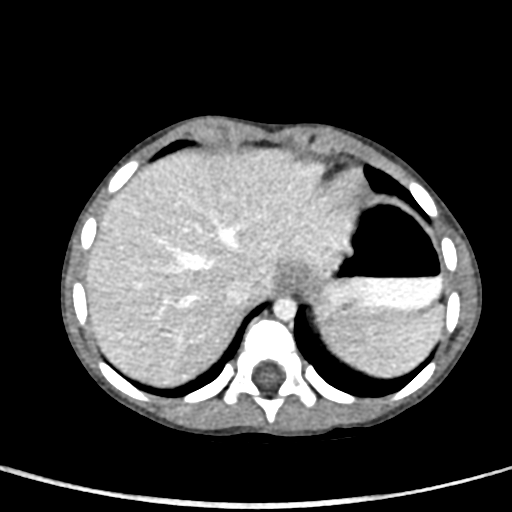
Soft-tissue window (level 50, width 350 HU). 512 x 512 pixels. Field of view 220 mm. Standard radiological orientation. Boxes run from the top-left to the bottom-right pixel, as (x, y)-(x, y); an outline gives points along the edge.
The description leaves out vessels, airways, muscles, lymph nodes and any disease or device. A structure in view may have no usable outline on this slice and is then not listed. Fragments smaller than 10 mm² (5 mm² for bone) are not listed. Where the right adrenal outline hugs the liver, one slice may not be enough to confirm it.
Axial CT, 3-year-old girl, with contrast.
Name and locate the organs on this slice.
The spinal canal is at outline (265, 359) (271, 359) (279, 362) (285, 370) (285, 379) (283, 383) (278, 389) (272, 392) (260, 390) (252, 380) (252, 370) (254, 366) (259, 361). Left lung: outline (301, 314) (313, 343) (334, 366) (352, 376) (356, 376) (373, 384) (392, 384) (404, 379) (407, 380) (406, 382) (398, 389) (380, 395) (351, 393) (329, 383) (300, 349) (296, 338) (296, 322); outline (368, 168) (388, 176) (397, 183) (408, 194) (411, 199) (408, 200) (405, 197) (399, 195) (395, 191) (383, 191) (381, 189) (375, 188) (370, 182) (367, 175). Heart: outline (317, 158) (344, 160) (359, 165) (363, 171) (363, 189) (357, 193) (350, 194) (334, 191) (314, 182) (304, 172) (302, 166) (306, 162). The esophagus is at outline (290, 262) (299, 263) (303, 267) (300, 274) (301, 291) (300, 293) (292, 297) (283, 297) (276, 295) (273, 291) (273, 284) (278, 270) (282, 264). Liver: outline (186, 148) (220, 155) (268, 148) (288, 150) (297, 156) (301, 172) (316, 186) (341, 195) (364, 197) (353, 209) (341, 247) (329, 267) (315, 272) (298, 260) (281, 261) (269, 285) (239, 317) (216, 359) (191, 379) (174, 387) (159, 388) (129, 377) (100, 349) (90, 316) (86, 276) (92, 245) (110, 200) (144, 166). Spleen at outline (439, 304) (443, 305) (445, 315) (438, 338) (418, 363) (396, 375) (378, 376) (351, 365) (327, 345) (322, 335) (323, 326) (332, 318) (354, 316) (404, 320) (415, 318). Stomach: outline (376, 198) (404, 205) (431, 232) (443, 265) (439, 296) (427, 309) (406, 317) (342, 313) (318, 323) (313, 303) (302, 293) (302, 277) (304, 274) (322, 274) (334, 265) (359, 205). The bones are at (74, 286)-(86, 319); (82, 221)-(95, 246); (102, 366)-(142, 398); (110, 163)-(135, 190); outline (264, 320) (276, 322) (287, 330) (304, 370) (312, 369) (327, 384) (348, 395) (350, 400) (342, 403) (315, 390) (314, 400) (310, 404) (295, 394) (282, 396) (280, 388) (286, 373) (273, 359) (263, 359) (253, 367) (251, 378) (256, 388) (255, 395) (241, 392) (229, 402) (224, 388) (205, 399) (189, 400) (190, 394) (212, 382) (225, 368) (237, 366) (249, 331) (255, 324); (259, 399)-(280, 418); (399, 366)-(432, 396); (411, 185)-(435, 214); (442, 240)-(455, 267); (446, 296)-(459, 328). The skin surface is at outline (198, 116) (233, 116) (267, 123) (315, 122) (344, 128) (392, 152) (437, 195) (461, 227) (475, 257) (481, 280) (481, 309) (465, 350) (430, 393) (404, 411) (367, 427) (307, 437) (216, 437) (179, 431) (157, 423) (117, 401) (92, 378) (68, 338) (60, 305) (62, 266) (74, 225) (96, 187) (127, 152) (153, 134).